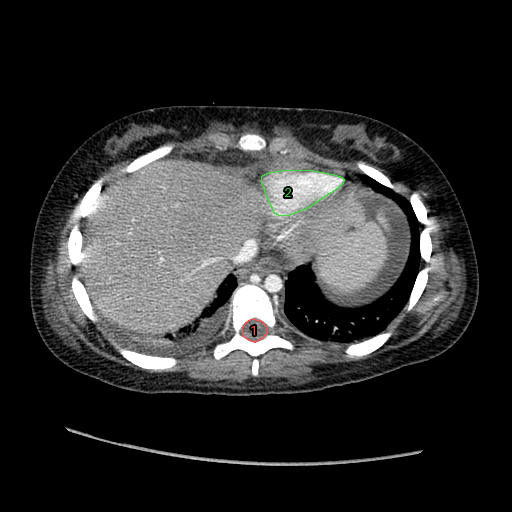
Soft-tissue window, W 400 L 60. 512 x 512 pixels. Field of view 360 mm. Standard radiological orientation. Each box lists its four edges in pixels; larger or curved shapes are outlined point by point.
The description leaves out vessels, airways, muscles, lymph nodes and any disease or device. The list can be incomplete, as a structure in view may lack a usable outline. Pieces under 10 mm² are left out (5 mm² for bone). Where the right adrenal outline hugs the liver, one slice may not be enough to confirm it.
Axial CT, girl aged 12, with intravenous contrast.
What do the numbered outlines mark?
1: spinal canal
2: heart
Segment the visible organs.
Spinal canal: outline (250, 319) (262, 321) (267, 328) (266, 334) (261, 339) (255, 342) (247, 339) (242, 334) (243, 325)
Right lung: outline (230, 275) (235, 279) (236, 285) (227, 300) (223, 304) (215, 305) (214, 302) (218, 295) (218, 290) (225, 279)
Left lung: outline (371, 180) (405, 198) (417, 219) (420, 263) (409, 297) (396, 316) (378, 333) (350, 341) (311, 337) (297, 328) (284, 312) (285, 283) (292, 270) (308, 265) (315, 283) (328, 301) (343, 308) (358, 308) (387, 292) (402, 273) (408, 259) (411, 242) (408, 219) (395, 201) (370, 186)
Heart: outline (282, 170) (313, 170) (340, 176) (344, 181) (338, 188) (311, 206) (289, 215) (278, 215) (273, 212) (267, 199) (261, 183) (261, 176) (269, 172)
Esophagus: left=247, top=263, right=259, bottom=275
Right breast: outline (169, 106) (184, 106) (199, 112) (202, 116) (201, 127) (190, 137) (167, 141) (125, 157) (87, 184) (72, 175) (68, 168) (72, 155) (98, 131) (130, 114)
Left breast: outline (312, 109) (357, 114) (394, 128) (424, 151) (421, 171) (399, 174) (364, 161) (335, 158) (311, 150) (296, 136) (293, 121) (298, 113)
Liver: outline (164, 159) (196, 162) (247, 178) (259, 185) (266, 200) (260, 225) (239, 250) (232, 269) (218, 284) (202, 311) (172, 332) (144, 334) (114, 323) (98, 307) (84, 275) (83, 243) (88, 221) (102, 195) (126, 176); outline (340, 191) (348, 192) (361, 204) (364, 217) (360, 225) (327, 240) (312, 256) (299, 263) (291, 264) (286, 261) (280, 249) (281, 237) (285, 231) (314, 205)
Spleen: outline (379, 213) (384, 216) (389, 228) (388, 251) (380, 271) (369, 284) (357, 291) (341, 293) (332, 289) (324, 282) (316, 267) (318, 253) (332, 242) (355, 231) (362, 223) (373, 220)
Bones: outline (74, 229) (82, 236) (82, 245) (80, 250) (81, 261) (77, 263) (72, 263) (69, 260) (69, 254) (67, 251) (67, 242) (72, 230); outline (75, 278) (84, 287) (88, 295) (90, 305) (92, 308) (92, 315) (95, 318) (94, 319) (91, 319) (83, 312) (75, 298) (72, 291) (72, 282); outline (100, 180) (100, 191) (97, 197) (91, 202) (88, 214) (80, 215) (78, 213) (77, 208) (87, 192); outline (124, 351) (132, 351) (156, 357) (166, 357) (172, 359) (174, 362) (173, 365) (169, 368) (143, 368) (126, 358) (122, 353); outline (164, 147) (170, 147) (170, 149) (161, 157) (151, 161) (134, 171) (127, 170) (128, 166) (136, 159); outline (236, 335) (239, 335) (251, 342) (262, 340) (270, 335) (276, 335) (289, 342) (291, 348) (273, 347) (257, 355) (251, 355) (242, 349) (233, 349) (219, 359) (216, 359) (214, 356) (214, 351) (216, 348) (219, 345) (228, 343); outline (244, 285) (254, 285) (265, 292) (268, 300) (271, 303) (275, 320) (272, 326) (269, 326) (264, 321) (254, 316) (245, 321) (238, 330) (234, 328) (232, 317) (232, 303) (234, 294); outline (247, 135) (255, 135) (259, 137) (264, 142) (264, 145) (259, 149) (244, 149) (241, 146) (240, 141) (241, 138); left=252, top=360, right=258, bottom=375; outline (381, 334) (389, 335) (385, 341) (373, 351) (361, 356) (352, 356) (347, 352) (352, 345) (361, 343); outline (361, 163) (372, 167) (380, 172) (388, 179) (392, 186) (390, 187) (385, 185) (365, 173) (359, 167) (359, 164); outline (423, 270) (426, 270) (427, 273) (426, 285) (417, 301) (411, 308) (408, 309) (410, 304) (411, 293) (416, 278) (418, 274); outline (414, 194) (417, 195) (418, 199) (426, 209) (426, 218) (429, 220) (427, 223) (420, 221) (416, 216) (410, 201) (411, 197); outline (425, 229) (427, 229) (432, 245) (431, 253) (429, 256) (430, 259) (428, 261) (422, 256) (420, 252) (420, 237)
Skin surface: outline (165, 106) (339, 110) (383, 122) (413, 140) (433, 159) (449, 182) (467, 222) (475, 251) (479, 278) (477, 302) (461, 336) (449, 348) (425, 361) (362, 381) (302, 393) (145, 393) (111, 385) (62, 362) (40, 336) (30, 303) (30, 252) (42, 203) (63, 165) (91, 135) (130, 114)